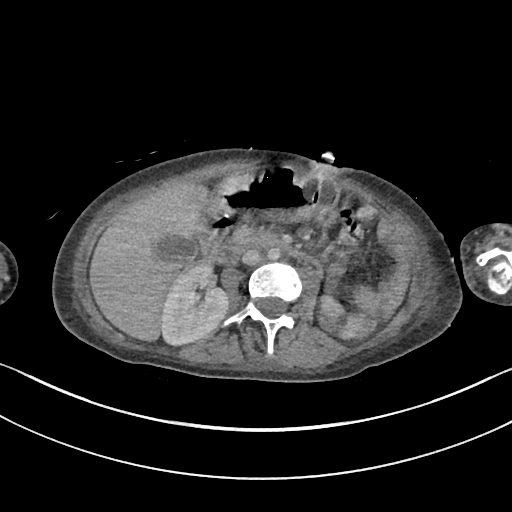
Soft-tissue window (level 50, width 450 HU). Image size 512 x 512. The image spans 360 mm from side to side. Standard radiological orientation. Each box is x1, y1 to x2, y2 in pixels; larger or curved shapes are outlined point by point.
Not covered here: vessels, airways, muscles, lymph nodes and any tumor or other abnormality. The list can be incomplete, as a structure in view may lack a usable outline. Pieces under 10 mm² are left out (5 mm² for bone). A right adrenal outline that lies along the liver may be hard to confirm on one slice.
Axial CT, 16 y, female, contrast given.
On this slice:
Liver: outline [181, 184, 196, 184, 207, 190, 205, 214, 197, 231, 167, 231, 154, 237, 147, 245, 147, 258, 153, 270, 177, 274, 163, 298, 159, 334, 156, 339, 145, 341, 117, 328, 100, 309, 90, 282, 92, 256, 104, 231, 125, 210, 151, 194]; x1=219 y1=174 x2=249 y2=189; 50.7 cm². The gallbladder is at x1=149 y1=232 x2=198 y2=271; 7.9 cm². Stomach: outline [276, 165, 306, 168, 333, 177, 340, 187, 337, 203, 323, 216, 303, 222, 248, 222, 237, 211, 225, 215, 207, 215, 212, 191, 243, 186, 258, 170]; 27.8 cm². Pancreas at x1=231 y1=227 x2=252 y2=243; 1.2 cm². The duodenum is at outline [233, 213, 240, 215, 230, 234, 230, 239, 234, 242, 242, 245, 253, 232, 264, 230, 276, 235, 287, 245, 312, 256, 321, 264, 322, 268, 318, 269, 307, 259, 290, 256, 278, 247, 272, 247, 267, 250, 248, 248, 235, 265, 224, 265, 207, 258, 200, 250, 200, 232, 214, 218, 223, 218]; 12.8 cm². Small intestine at outline [347, 203, 369, 206, 391, 223, 407, 249, 411, 276, 403, 299, 386, 320, 368, 320, 358, 325, 350, 338, 338, 338, 322, 327, 329, 318, 320, 308, 320, 299, 340, 233, 341, 208] with a hole [374, 217, 380, 219, 378, 240, 395, 258, 397, 267, 376, 288, 358, 284, 354, 288, 354, 297, 359, 311, 350, 314, 335, 297, 335, 291, 352, 255, 362, 242, 364, 225]; 30.1 cm². Large intestine at x1=318 y1=212 x2=339 y2=229; x1=354 y1=321 x2=376 y2=339; 2.7 cm². The right kidney is at outline [200, 260, 209, 261, 213, 265, 213, 270, 208, 279, 196, 290, 193, 304, 196, 307, 200, 306, 214, 287, 220, 287, 227, 296, 228, 309, 220, 322, 205, 335, 189, 343, 172, 345, 165, 341, 162, 332, 164, 302, 180, 274]; 18.3 cm². Left kidney: x1=318 y1=315 x2=327 y2=323. The bones are at outline [249, 303, 252, 303, 254, 307, 263, 316, 270, 320, 277, 319, 282, 315, 288, 316, 293, 320, 293, 324, 290, 328, 285, 325, 282, 325, 276, 330, 273, 337, 273, 350, 271, 353, 268, 352, 268, 336, 266, 327, 261, 320, 255, 320, 249, 314, 247, 314, 239, 322, 231, 321, 227, 324, 224, 324, 226, 320, 236, 315]; x1=249 y1=263 x2=301 y2=300; outline [494, 248, 510, 252, 511, 271, 510, 277, 505, 281, 505, 283, 501, 276, 505, 269, 494, 269, 494, 267, 499, 263, 505, 262, 508, 265, 510, 263, 508, 258, 504, 254, 501, 253, 491, 257, 483, 265, 480, 265, 477, 261, 477, 258, 481, 254]; x1=489 y1=279 x2=510 y2=293. Skin surface: outline [216, 148, 259, 148, 312, 157, 322, 164, 350, 166, 370, 172, 406, 192, 425, 211, 449, 245, 448, 252, 458, 276, 462, 301, 448, 327, 428, 343, 397, 359, 351, 377, 312, 383, 218, 379, 128, 363, 73, 335, 54, 307, 52, 280, 58, 253, 76, 219, 99, 194, 125, 176, 158, 162]; outline [493, 223, 510, 223, 511, 225, 510, 305, 493, 303, 474, 294, 467, 285, 461, 255, 458, 254, 461, 242, 470, 232].